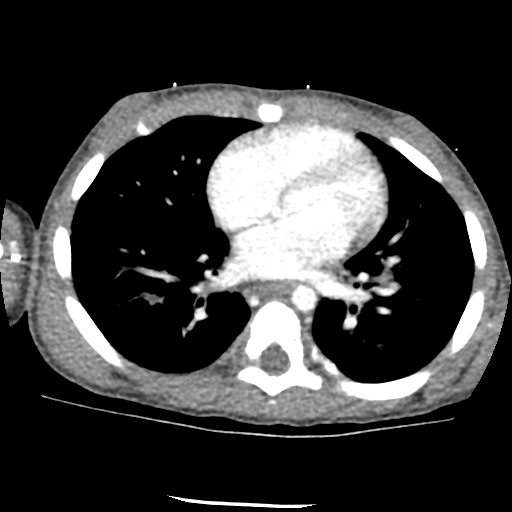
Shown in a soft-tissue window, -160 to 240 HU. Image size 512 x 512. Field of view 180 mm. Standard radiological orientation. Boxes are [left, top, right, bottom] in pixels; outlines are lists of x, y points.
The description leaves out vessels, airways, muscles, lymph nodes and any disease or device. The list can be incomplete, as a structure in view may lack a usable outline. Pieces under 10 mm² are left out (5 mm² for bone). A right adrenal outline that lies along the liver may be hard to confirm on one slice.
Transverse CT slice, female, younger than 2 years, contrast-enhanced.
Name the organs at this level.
Right lung, right nipple area, heart, esophagus, vertebral canal, left lung and left nipple area.
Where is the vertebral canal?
At [261, 348, 286, 372].
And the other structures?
Right lung: outline 186,115 244,118 258,124 230,141 209,169 207,200 216,225 227,236 230,249 217,273 206,270 204,278 191,288 202,298 223,291 239,292 250,308 250,316 227,349 207,366 186,373 164,373 142,367 124,357 111,345 80,302 72,280 71,222 78,201 116,150 134,138 148,135 166,122
Right nipple area: outline 141,93 146,93 151,96 151,101 146,107 137,111 129,117 109,137 101,137 97,134 98,128 103,119 119,102 130,96
Heart: outline 290,122 352,131 353,136 377,160 387,185 387,210 376,233 329,277 313,286 287,279 242,279 230,239 216,223 207,195 210,170 232,141 260,128
Esophagus: [254, 282, 294, 299]
Left lung: outline 364,136 398,152 445,191 463,217 473,259 471,288 445,344 418,369 386,381 353,379 320,348 312,332 316,311 323,300 340,302 345,308 335,337 343,332 352,336 367,306 372,308 369,312 373,316 392,315 393,310 385,302 403,287 394,274 394,269 402,266 402,256 399,253 384,254 407,230 410,224 408,217 385,245 373,253 381,265 377,273 363,269 355,271 348,266 348,262 376,238 390,214 388,175
Left nipple area: [393, 114, 436, 148]
Bone: [53, 227, 70, 277]; outline 68,296 78,302 84,309 116,354 121,365 116,365 106,360 84,338 73,322 66,307 66,298; [71, 154, 103, 199]; [137, 123, 148, 134]; outline 271,304 284,305 298,319 302,362 309,372 321,378 319,388 292,385 271,395 257,385 238,377 238,374 247,367 257,367 270,376 278,376 285,373 291,365 288,354 275,341 263,349 255,359 251,359 245,351 250,338 250,324 264,308; [258, 103, 281, 121]; [324, 361, 337, 374]; outline 421,372 428,372 429,375 424,383 417,389 408,395 385,400 369,400 354,395 349,395 341,388 340,383 346,381 360,384 384,385 397,382; outline 390,138 400,139 424,155 438,171 441,179 435,179 414,164 392,144; outline 478,291 480,291 483,295 483,308 480,318 469,339 457,351 452,352 452,342 456,328 470,298; [465, 211, 486, 268]
Body surface (skin): outline 200,83 321,89 351,95 415,118 454,153 479,191 510,255 507,261 510,270 507,303 510,309 481,374 463,397 436,411 399,420 329,427 266,427 181,415 105,397 74,384 50,366 27,331 1,307 1,209 30,208 43,202 86,136 122,99 141,92